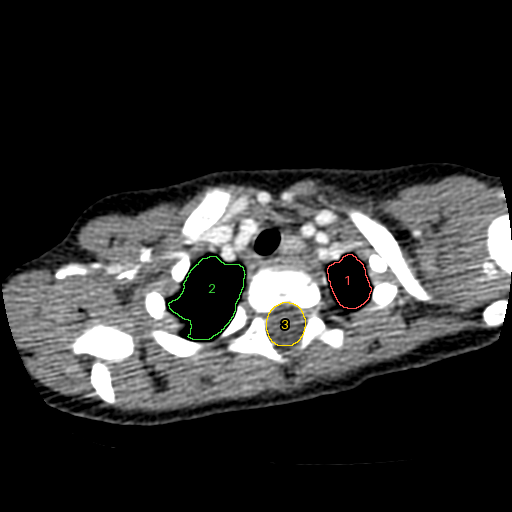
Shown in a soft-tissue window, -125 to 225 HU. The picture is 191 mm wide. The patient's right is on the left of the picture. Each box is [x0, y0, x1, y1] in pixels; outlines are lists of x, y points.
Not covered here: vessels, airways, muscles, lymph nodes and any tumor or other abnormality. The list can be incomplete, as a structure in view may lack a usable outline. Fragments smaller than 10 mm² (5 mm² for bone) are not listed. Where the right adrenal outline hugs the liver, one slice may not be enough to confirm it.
Axial CT, 2-year-old male, IV and oral contrast given.
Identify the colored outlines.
1: left lung
2: right lung
3: spinal canal
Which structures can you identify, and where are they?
Right lung: outline 209,256 216,256 225,264 242,266 245,274 243,287 235,304 233,316 224,328 209,339 192,339 187,336 190,333 190,321 173,312 168,303 180,295 190,270 202,258
Spinal canal: [266, 302, 305, 345]
Esophagus: [279, 234, 304, 254]
Left lung: [327, 254, 371, 308]
Skeleton: [73, 325, 133, 360]; [91, 363, 114, 402]; [145, 291, 164, 319]; [153, 331, 200, 356]; [171, 255, 189, 281]; outline 215,190 225,192 229,195 229,199 221,216 214,224 208,228 204,228 192,234 191,236 184,234 182,230 186,220 203,201 207,194; [223, 307, 246, 335]; outline 257,317 261,318 264,321 265,334 273,349 280,356 280,360 272,359 259,353 243,353 235,351 230,348 234,341 241,337 248,330 253,320; [248, 269, 319, 312]; outline 313,315 321,320 326,331 340,330 342,332 342,342 339,346 334,347 321,339 319,335 316,335 305,346 302,347 302,340 305,328 309,319; outline 355,212 366,216 389,232 396,242 410,273 425,292 428,297 427,299 420,299 411,294 389,266 382,272 376,272 371,268 369,257 377,252 353,221 351,215; [373, 282, 397, 307]; [484, 300, 506, 325]; [487, 215, 511, 272]
Outer skin contour: outline 416,162 453,163 482,172 498,184 510,201 510,207 507,206 511,228 511,281 507,304 510,311 495,337 484,347 436,364 386,375 333,395 165,425 119,425 78,417 51,404 34,383 1,309 1,304 4,304 1,280 53,245 97,200 125,190 168,184 226,169 382,167